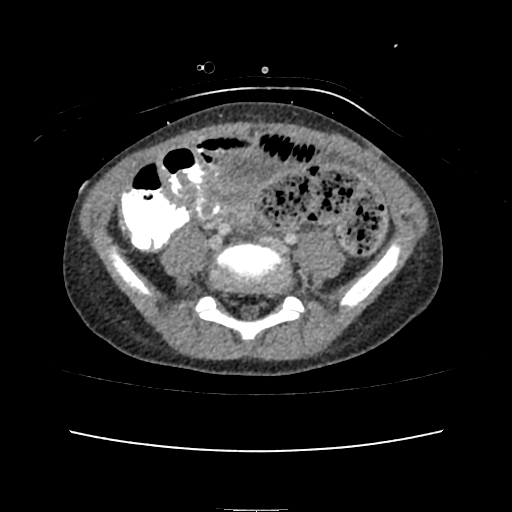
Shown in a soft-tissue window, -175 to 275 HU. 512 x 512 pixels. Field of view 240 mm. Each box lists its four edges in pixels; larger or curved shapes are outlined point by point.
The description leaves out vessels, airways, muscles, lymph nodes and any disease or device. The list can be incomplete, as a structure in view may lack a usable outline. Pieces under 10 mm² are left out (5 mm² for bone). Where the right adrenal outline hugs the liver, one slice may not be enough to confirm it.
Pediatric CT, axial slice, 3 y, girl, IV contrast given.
Anatomy:
The small intestine is at outline (267, 131) (313, 142) (320, 147) (322, 157) (319, 161) (285, 167) (277, 161) (247, 153) (221, 153) (214, 163) (214, 177) (222, 196) (235, 208) (227, 215) (197, 220) (186, 203) (177, 203) (166, 195) (165, 181) (158, 163) (158, 157) (164, 151) (210, 136) (253, 136). Large intestine: outline (150, 161) (157, 163) (163, 181) (164, 195) (171, 202) (186, 206) (190, 219) (173, 233) (163, 247) (155, 251) (143, 251) (125, 238) (118, 221) (117, 206) (120, 193) (128, 178) (140, 166); outline (312, 164) (355, 168) (368, 176) (383, 194) (388, 209) (387, 229) (370, 255) (359, 256) (346, 251) (340, 245) (333, 225) (303, 222) (288, 229) (270, 229) (258, 220) (253, 207) (258, 189) (283, 172). Urinary bladder: left=216, top=153, right=279, bottom=194. Bones at outline (114, 253) (143, 283) (147, 289) (147, 293) (144, 293) (137, 288) (133, 287) (122, 277) (114, 266) (114, 261) (112, 258) (112, 254); outline (207, 296) (213, 299) (216, 308) (221, 313) (241, 322) (255, 322) (277, 313) (282, 308) (285, 299) (289, 296) (296, 298) (301, 303) (303, 310) (295, 319) (281, 321) (266, 327) (260, 330) (251, 339) (245, 339) (239, 331) (232, 327) (200, 317) (196, 310) (196, 306) (202, 298); left=218, top=245, right=281, bottom=277; outline (393, 245) (395, 245) (399, 249) (396, 264) (393, 269) (364, 298) (356, 304) (343, 304) (341, 301) (346, 293) (377, 264). Skin surface at outline (236, 100) (283, 101) (324, 114) (377, 146) (412, 176) (428, 196) (441, 236) (439, 284) (429, 304) (416, 318) (373, 349) (332, 365) (288, 375) (205, 373) (151, 363) (122, 352) (97, 335) (72, 304) (64, 280) (64, 245) (74, 203) (86, 181) (116, 155) (166, 124) (202, 108).